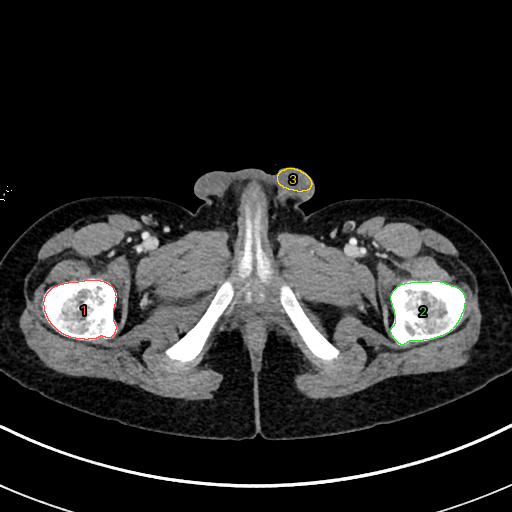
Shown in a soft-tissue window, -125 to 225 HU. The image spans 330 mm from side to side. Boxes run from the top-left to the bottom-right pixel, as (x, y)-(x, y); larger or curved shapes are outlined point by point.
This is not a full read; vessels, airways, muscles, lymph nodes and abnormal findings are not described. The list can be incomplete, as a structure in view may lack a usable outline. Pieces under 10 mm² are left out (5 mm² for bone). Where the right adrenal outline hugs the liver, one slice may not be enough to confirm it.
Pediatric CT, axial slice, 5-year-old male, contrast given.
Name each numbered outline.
1: upper right femur
2: upper left femur
3: gonad
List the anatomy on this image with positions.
Upper right femur at outline (84, 280) (104, 281) (115, 291) (113, 320) (116, 329) (111, 337) (101, 335) (88, 339) (70, 337) (58, 331) (46, 316) (43, 301) (52, 287). Rectum at (246, 320)-(264, 345). The gonad is at (277, 168)-(312, 191). The upper left femur is at outline (431, 281) (444, 282) (463, 292) (465, 303) (458, 322) (453, 329) (443, 335) (430, 339) (410, 340) (404, 344) (398, 343) (390, 332) (395, 322) (390, 300) (392, 291) (400, 284). The remaining bones are at outline (227, 282) (229, 283) (233, 293) (231, 299) (211, 327) (199, 353) (187, 361) (172, 359) (167, 354) (167, 350) (183, 338) (198, 323) (207, 311) (220, 288); outline (285, 283) (291, 287) (296, 301) (311, 324) (337, 350) (338, 353) (336, 356) (331, 359) (323, 359) (318, 357) (309, 348) (282, 303) (279, 288) (282, 284). The body surface (skin) is at outline (283, 168) (296, 168) (310, 178) (313, 189) (309, 205) (312, 208) (355, 198) (406, 198) (436, 206) (472, 230) (510, 278) (510, 373) (461, 399) (404, 421) (335, 437) (285, 442) (259, 437) (236, 441) (191, 440) (147, 433) (52, 401) (1, 374) (1, 255) (41, 217) (69, 202) (95, 196) (146, 196) (190, 207) (196, 202) (198, 180) (209, 172) (274, 171).